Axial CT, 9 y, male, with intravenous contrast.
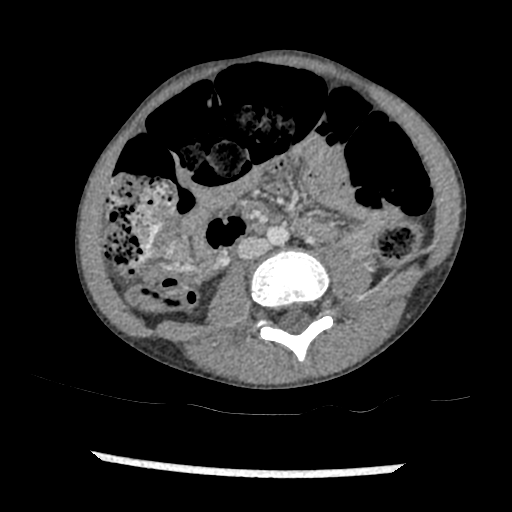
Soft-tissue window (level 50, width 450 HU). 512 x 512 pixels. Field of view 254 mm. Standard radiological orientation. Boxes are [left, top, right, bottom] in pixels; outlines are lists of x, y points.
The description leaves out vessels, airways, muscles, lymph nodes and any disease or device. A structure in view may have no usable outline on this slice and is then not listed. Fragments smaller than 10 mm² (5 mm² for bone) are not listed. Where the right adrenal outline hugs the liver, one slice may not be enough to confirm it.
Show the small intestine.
Outline 322,118 337,138 353,201 369,210 389,209 403,214 401,219 386,223 375,232 371,241 379,263 375,270 369,271 336,245 317,249 312,236 302,238 292,234 289,226 295,214 331,226 346,223 341,214 323,207 305,191 295,188 287,199 258,187 243,195 247,199 271,204 286,217 272,224 265,213 250,209 248,218 263,223 265,232 244,236 230,253 222,249 215,257 222,270 199,289 148,261 162,225 172,218 185,216 198,206 196,190 199,187 220,188 242,180 258,166 297,147; 38.4 cm².
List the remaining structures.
- Large intestine: outline 244,60 267,60 317,71 337,83 357,88 398,121 415,142 433,182 435,198 422,220 424,240 415,256 406,263 394,267 381,264 373,247 374,236 382,227 403,219 405,215 390,208 369,209 354,201 338,137 322,117 299,144 256,166 242,178 218,187 199,186 195,189 197,205 183,215 170,217 160,226 146,261 195,289 199,294 199,304 190,311 177,313 138,311 117,293 101,251 103,202 116,156 152,108 199,78; 95.3 cm²
- Bones: outline 289,251 307,254 322,266 328,279 325,290 312,300 292,301 273,306 262,305 255,301 252,297 252,280 258,267 266,260; outline 325,315 331,317 332,325 322,330 309,343 305,351 304,358 301,361 287,346 273,340 265,340 260,335 260,330 264,326 280,329 292,335 299,335 311,323 322,318
- Skin surface: outline 275,48 291,48 293,52 336,62 390,91 420,114 442,139 459,170 465,195 465,221 457,254 441,287 418,319 392,344 361,366 325,381 299,387 256,389 215,381 166,365 134,348 109,329 90,305 82,288 75,256 75,228 80,199 94,166 124,125 154,92 176,75 204,65 205,61